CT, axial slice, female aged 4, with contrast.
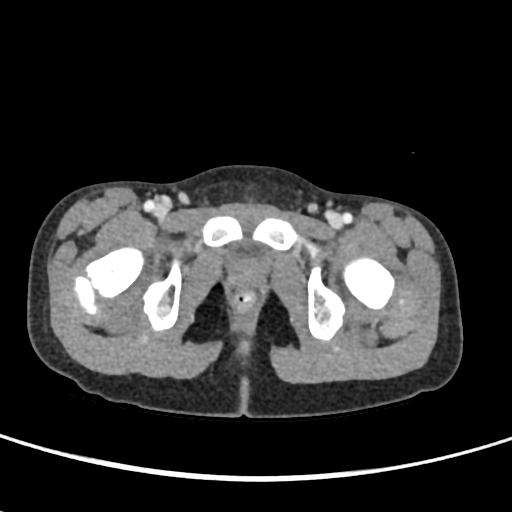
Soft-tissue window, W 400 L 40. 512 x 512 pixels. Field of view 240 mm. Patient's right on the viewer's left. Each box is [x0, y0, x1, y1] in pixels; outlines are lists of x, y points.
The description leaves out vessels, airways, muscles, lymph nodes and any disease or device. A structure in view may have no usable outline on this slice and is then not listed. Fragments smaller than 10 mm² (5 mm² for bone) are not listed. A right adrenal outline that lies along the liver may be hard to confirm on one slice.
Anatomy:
- Urinary bladder: [228, 241, 266, 259]; 1.4 cm²
- Rectum: [232, 289, 259, 315]; 1.2 cm²
- Right proximal femur: outline 127,247 135,248 142,254 142,264 139,273 122,291 113,296 107,297 94,288 94,305 96,309 93,313 85,311 75,294 76,278 78,276 86,278 88,276 86,268 90,264 107,254; 5.5 cm²
- Left proximal femur: [343, 256, 394, 308]; 4.3 cm²
- Other bones: [143, 262, 181, 330]; [203, 216, 241, 246]; [253, 218, 297, 250]; [308, 267, 344, 340]
- Skin surface: outline 227,165 280,168 329,190 398,202 430,220 449,248 457,277 463,341 461,357 452,376 440,387 409,401 366,413 300,421 206,420 160,415 111,403 83,390 47,366 30,341 26,305 32,247 38,230 53,207 68,194 97,183 167,182